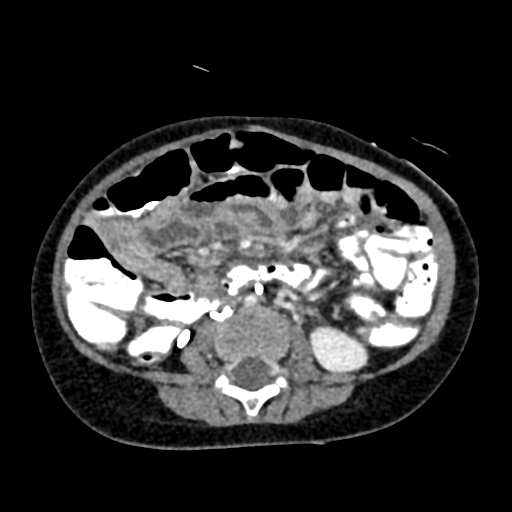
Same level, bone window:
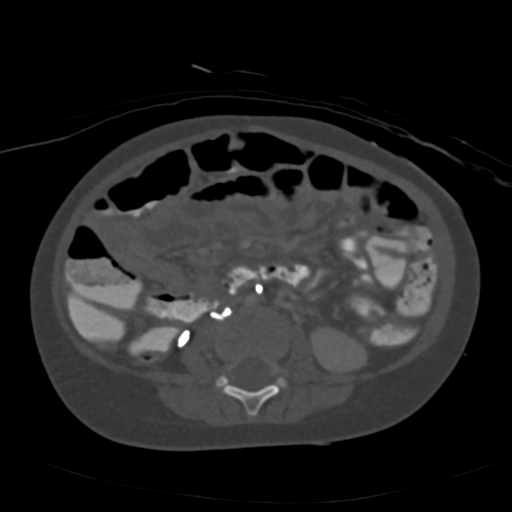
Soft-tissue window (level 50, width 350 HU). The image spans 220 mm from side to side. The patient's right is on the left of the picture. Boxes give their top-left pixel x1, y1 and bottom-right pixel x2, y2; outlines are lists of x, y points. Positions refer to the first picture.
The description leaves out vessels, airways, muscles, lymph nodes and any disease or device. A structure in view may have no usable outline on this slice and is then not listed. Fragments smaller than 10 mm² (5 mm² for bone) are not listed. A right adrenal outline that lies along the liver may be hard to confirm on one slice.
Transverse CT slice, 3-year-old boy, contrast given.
Structures:
[{"structure": "large bowel", "location": ["outline [80, 221, 97, 231, 120, 263, 142, 276, 144, 285, 137, 318, 181, 328, 163, 360, 139, 364, 122, 349, 105, 350, 87, 343, 74, 329, 64, 301, 61, 265, 71, 233]", "outline [244, 128, 269, 130, 314, 148, 317, 153, 301, 167, 281, 165, 266, 173, 237, 172, 208, 179, 177, 197, 161, 199, 138, 219, 100, 214, 90, 208, 98, 193, 155, 156, 206, 136]", "outline [424, 213, 433, 230, 439, 260, 431, 307, 418, 333, 409, 343, 387, 349, 372, 347, 356, 333, 355, 314, 344, 306, 342, 299, 352, 290, 365, 290, 384, 297, 401, 288, 410, 262, 413, 231]"]},
{"structure": "small bowel", "location": ["outline [320, 152, 336, 155, 391, 179, 408, 191, 421, 207, 411, 231, 403, 279, 398, 288, 386, 295, 354, 286, 355, 272, 334, 249, 332, 230, 324, 220, 313, 229, 288, 235, 251, 233, 235, 240, 218, 238, 163, 254, 176, 262, 189, 280, 212, 269, 220, 270, 237, 259, 297, 259, 330, 268, 332, 276, 311, 292, 301, 294, 275, 279, 269, 283, 256, 281, 237, 299, 221, 308, 208, 310, 189, 327, 141, 319, 138, 312, 145, 289, 144, 276, 118, 259, 100, 232, 84, 219, 91, 211, 102, 216, 138, 221, 162, 200, 179, 198, 204, 182, 233, 174, 264, 175, 279, 167, 302, 168]"]},
{"structure": "left kidney", "location": ["outline [321, 326, 331, 326, 358, 340, 367, 352, 367, 361, 365, 364, 348, 371, 329, 371, 325, 369, 317, 360, 311, 342, 312, 330]"]},
{"structure": "bone", "location": ["outline [222, 375, 227, 378, 228, 383, 230, 385, 249, 392, 254, 392, 267, 385, 274, 384, 280, 377, 283, 378, 285, 381, 285, 385, 281, 386, 279, 388, 279, 391, 275, 395, 266, 399, 261, 404, 255, 415, 250, 415, 247, 412, 244, 404, 239, 399, 224, 393, 222, 391, 222, 388, 216, 385, 216, 381]"]},
{"structure": "body surface (skin)", "location": ["outline [215, 116, 251, 119, 296, 117, 331, 124, 413, 163, 457, 204, 471, 234, 478, 261, 479, 289, 475, 316, 465, 346, 447, 377, 421, 406, 405, 418, 378, 431, 321, 444, 164, 450, 129, 445, 98, 433, 79, 419, 58, 394, 38, 349, 30, 301, 34, 263, 50, 223, 82, 178, 120, 145, 167, 124]"]}]